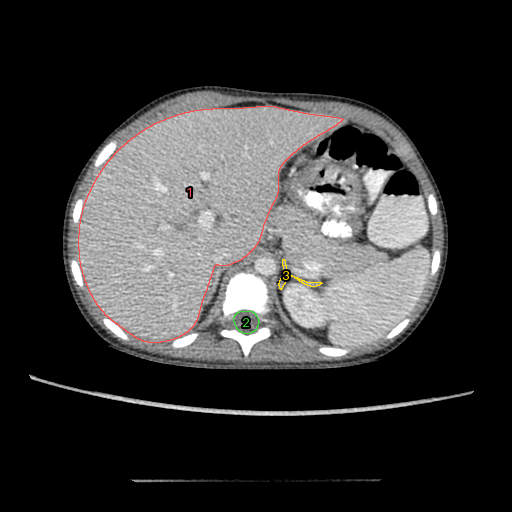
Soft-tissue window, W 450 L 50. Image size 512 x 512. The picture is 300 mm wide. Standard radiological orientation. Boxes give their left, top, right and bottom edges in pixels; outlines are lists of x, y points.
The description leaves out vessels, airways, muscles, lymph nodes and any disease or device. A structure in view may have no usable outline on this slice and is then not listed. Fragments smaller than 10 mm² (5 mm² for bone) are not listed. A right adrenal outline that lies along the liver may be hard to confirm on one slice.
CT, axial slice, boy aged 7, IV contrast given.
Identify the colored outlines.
1: liver
2: spinal canal
3: left adrenal gland
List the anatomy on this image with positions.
Liver: outline (256, 106) (275, 106) (343, 119) (304, 144) (282, 164) (278, 171) (277, 196) (259, 241) (242, 259) (214, 266) (194, 325) (179, 337) (166, 341) (148, 342) (136, 338) (99, 308) (80, 267) (80, 217) (96, 177) (121, 146) (156, 122) (193, 110)
Right adrenal gland: outline (216, 268) (223, 268) (223, 270) (218, 278) (216, 286) (209, 301) (206, 303) (206, 297) (212, 285)
Spinal canal: left=233, top=311, right=259, bottom=333
Pancreas: outline (284, 203) (296, 206) (313, 216) (316, 219) (314, 231) (316, 234) (335, 240) (340, 245) (355, 243) (373, 246) (379, 252) (387, 253) (388, 258) (363, 269) (334, 276) (321, 275) (293, 265) (284, 255) (281, 232) (269, 223) (271, 213)
Left adrenal gland: outline (282, 259) (285, 260) (287, 271) (291, 275) (307, 282) (322, 283) (316, 286) (310, 286) (302, 283) (293, 276) (291, 276) (287, 279) (282, 288) (280, 289) (278, 283) (283, 272)
Left kidney: left=283, top=282, right=326, bottom=328
Stomach: outline (314, 161) (340, 164) (356, 176) (360, 185) (360, 197) (351, 213) (322, 212) (303, 205) (290, 197) (286, 190) (286, 182)
Large intestine: outline (346, 122) (355, 123) (384, 139) (415, 177) (429, 224) (427, 233) (418, 241) (397, 249) (384, 249) (372, 243) (366, 229) (374, 206) (366, 202) (359, 172) (340, 161) (309, 156) (309, 151) (321, 137)
Small intestine: left=320, top=215, right=362, bottom=239
Spleen: outline (416, 247) (427, 249) (430, 259) (425, 283) (409, 312) (386, 333) (369, 343) (358, 346) (332, 343) (328, 338) (325, 306) (329, 289) (348, 276) (393, 260)
Skeleton: left=71, top=260, right=82, bottom=286; left=73, top=199, right=82, bottom=222; left=95, top=142, right=115, bottom=166; left=103, top=319, right=127, bottom=339; left=173, top=333, right=197, bottom=347; outline (261, 328) (267, 328) (269, 330) (269, 335) (266, 338) (253, 344) (247, 355) (245, 355) (242, 347) (237, 340) (230, 337) (225, 337) (221, 334) (223, 330) (235, 330) (244, 335) (249, 335) (255, 333); left=223, top=273, right=267, bottom=315; left=320, top=347, right=346, bottom=356; left=387, top=319, right=408, bottom=338; left=428, top=195, right=437, bottom=214; left=431, top=251, right=439, bottom=273
Outer skin contour: outline (198, 86) (350, 98) (378, 109) (408, 136) (443, 202) (447, 254) (443, 277) (432, 304) (397, 347) (372, 361) (342, 367) (214, 369) (161, 363) (131, 355) (110, 345) (88, 323) (72, 295) (62, 251) (64, 216) (72, 188) (96, 149) (126, 119) (163, 95)